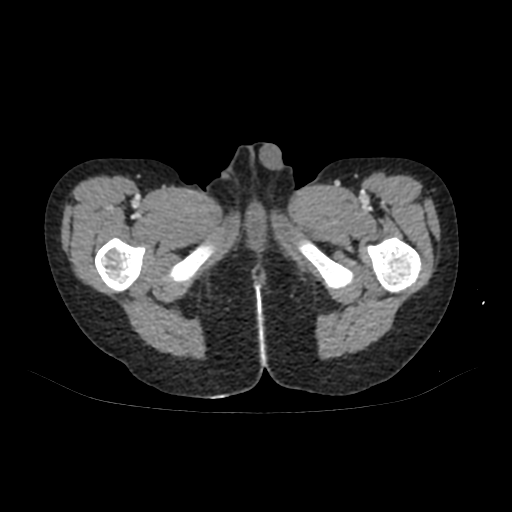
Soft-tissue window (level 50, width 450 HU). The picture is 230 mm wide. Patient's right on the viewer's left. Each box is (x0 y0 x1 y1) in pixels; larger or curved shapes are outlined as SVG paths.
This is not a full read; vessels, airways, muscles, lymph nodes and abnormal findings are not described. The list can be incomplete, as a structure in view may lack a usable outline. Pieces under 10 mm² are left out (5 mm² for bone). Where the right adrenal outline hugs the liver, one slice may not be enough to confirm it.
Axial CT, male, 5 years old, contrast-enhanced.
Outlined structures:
Right proximal femur: (95 238 144 290)
Gonad (testis): (259 144 281 169)
Left proximal femur: (368 239 419 290)
Other bones: outline M203 246H208L211 250L207 258L189 278L185 280L176 281L170 275L173 267L184 260L198 248Z; outline M305 243L313 245L329 259L349 270L352 273L351 280L340 287L336 288L329 286L318 269L301 251L300 247Z
Skin surface: outline M256 141L277 144L288 166L300 178H309L330 164L349 158L394 157L427 167L447 189L455 211L458 238L453 291L428 339L400 370L386 380L348 395L316 394L273 381H263L236 395L217 399L173 395L145 383L99 348L83 332L62 299L48 260L45 215L52 191L66 173L91 160L133 158L162 163L183 178L202 183L220 172L237 152Z